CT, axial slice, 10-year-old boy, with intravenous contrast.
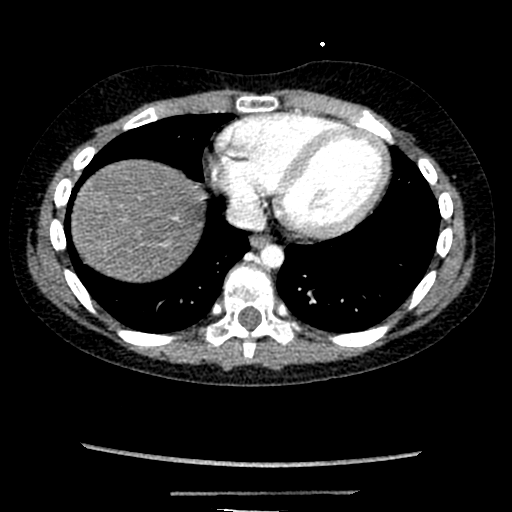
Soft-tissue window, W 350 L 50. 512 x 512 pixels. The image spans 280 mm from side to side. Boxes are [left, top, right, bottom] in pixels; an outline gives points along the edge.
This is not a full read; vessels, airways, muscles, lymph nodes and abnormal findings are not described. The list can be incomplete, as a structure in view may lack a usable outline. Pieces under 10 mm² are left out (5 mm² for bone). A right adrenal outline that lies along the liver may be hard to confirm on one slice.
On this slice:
| Organ or tissue | Where |
|---|---|
| Vertebral canal | [239, 308, 260, 327] |
| Right lung | outline 211,212 234,230 242,231 248,249 225,272 219,292 206,312 184,327 149,331 125,323 90,292 72,262 71,251 97,278 130,286 162,282 180,271 193,256 202,241 with a hole 164,297 168,299 154,314 155,303; outline 207,114 228,114 231,117 218,125 207,138 199,159 200,179 190,175 181,166 153,157 140,156 109,161 84,177 84,171 94,157 119,136 166,118 |
| Left lung | outline 393,149 415,165 437,203 437,236 425,271 392,311 366,327 343,330 313,325 296,315 278,291 278,275 286,259 286,249 294,245 314,246 338,238 352,231 379,208 394,176 with a hole 311,287 315,288 318,302 310,306 305,292 |
| Heart | outline 274,113 337,120 367,130 382,140 391,157 391,176 382,199 364,219 343,233 314,242 297,242 273,233 238,228 227,220 212,199 204,179 202,155 206,144 212,134 227,122 248,115 |
| Esophagus | [250, 234, 270, 249] |
| Liver | outline 126,159 150,160 174,168 194,181 206,198 203,229 194,249 175,270 151,282 123,281 98,271 80,254 72,232 74,203 85,181 104,166 |
| Bone | [50, 220, 65, 249]; [54, 179, 71, 205]; outline 66,270 74,274 84,287 88,294 93,311 87,308 72,291 65,278 64,272; [74, 147, 94, 169]; [119, 331, 169, 346]; outline 151,107 154,109 156,116 155,120 149,121 135,127 124,128 125,124 134,116; outline 245,268 252,271 261,269 269,278 273,302 271,313 281,322 289,324 294,333 292,341 283,343 269,334 253,335 253,331 262,321 262,314 252,305 242,308 237,315 239,324 247,331 246,336 233,335 218,345 214,345 206,338 208,327 221,320 227,313 224,292 227,280 234,272 242,272; [236, 94, 281, 113]; [243, 343, 255, 357]; [295, 326, 301, 332]; outline 380,327 385,328 383,334 367,345 355,347 341,346 335,341 336,337 344,334 364,332; outline 364,111 367,111 371,114 389,132 389,139 377,135 365,128 356,125 354,119 355,115 359,112; outline 433,273 435,273 434,281 427,292 418,303 410,307 415,289 425,278; [418, 159, 437, 183]; [437, 228, 452, 256]; [439, 193, 452, 218] |
| Body surface (skin) | outline 316,60 372,64 411,80 441,105 475,152 493,202 495,257 483,298 460,324 425,350 365,373 297,385 236,387 165,379 102,361 67,343 33,313 18,289 10,262 10,209 26,158 44,130 72,100 107,76 139,66 171,64 253,74 280,71 |